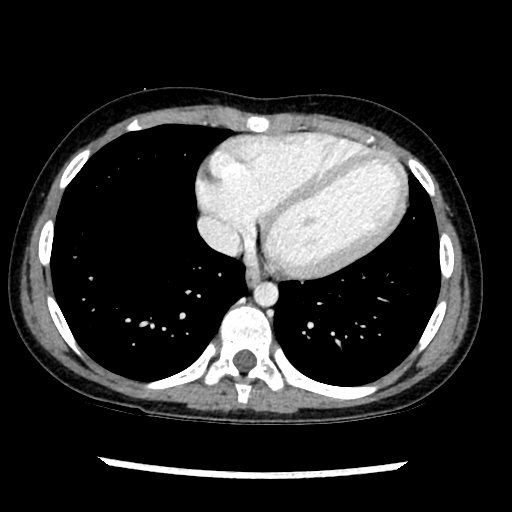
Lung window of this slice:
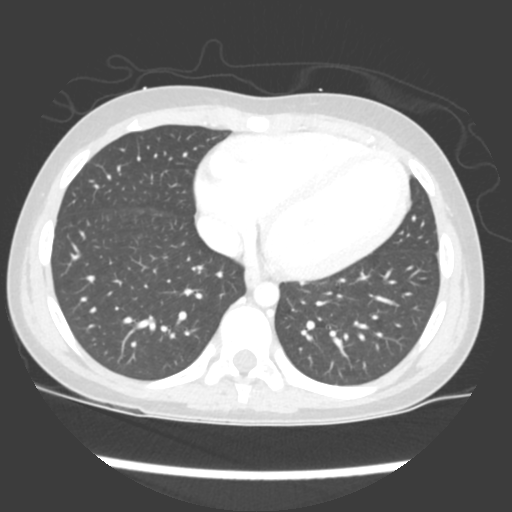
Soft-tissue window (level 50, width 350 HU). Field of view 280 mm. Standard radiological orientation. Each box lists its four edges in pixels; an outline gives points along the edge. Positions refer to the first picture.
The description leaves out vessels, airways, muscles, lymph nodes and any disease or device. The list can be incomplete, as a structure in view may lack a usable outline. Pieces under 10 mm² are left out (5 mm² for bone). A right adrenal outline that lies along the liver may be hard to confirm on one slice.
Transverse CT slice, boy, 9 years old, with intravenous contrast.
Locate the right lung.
Outline (166, 124) (229, 131) (203, 156) (195, 170) (193, 218) (199, 237) (212, 250) (232, 258) (243, 267) (245, 292) (225, 310) (203, 350) (186, 367) (160, 379) (135, 379) (105, 367) (78, 342) (56, 298) (50, 259) (56, 218) (64, 193) (84, 165) (121, 136) with a hole (150, 316) (156, 323) (153, 330) (148, 326) (135, 326).
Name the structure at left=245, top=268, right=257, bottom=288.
Esophagus.
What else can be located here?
Spinal canal: left=232, top=349, right=257, bottom=371
Left lung: outline (412, 177) (425, 191) (433, 211) (439, 265) (435, 304) (419, 338) (394, 367) (376, 379) (357, 385) (338, 385) (309, 377) (288, 358) (274, 328) (280, 284) (298, 282) (302, 286) (321, 280) (372, 253) (395, 232) (409, 210) with a hole (377, 295) (393, 303) (381, 302) (375, 298) with a hole (309, 319) (314, 323) (308, 331) (312, 337) (310, 340) (301, 334) with a hole (331, 329) (342, 341) (345, 356) (329, 335)
Heart: outline (304, 131) (331, 134) (391, 152) (405, 172) (407, 195) (399, 223) (375, 246) (330, 273) (294, 280) (256, 269) (217, 250) (203, 238) (197, 228) (200, 207) (196, 197) (196, 177) (208, 155) (232, 136) (250, 133) (283, 135)
Skeleton: left=38, top=221, right=53, bottom=263; outline (49, 297) (56, 303) (59, 308) (71, 333) (74, 345) (78, 352) (69, 345) (56, 327) (48, 307); outline (86, 150) (88, 151) (88, 154) (82, 166) (74, 176) (63, 187) (61, 187) (60, 182) (65, 169) (76, 156); left=128, top=120, right=140, bottom=129; outline (211, 344) (214, 347) (215, 351) (210, 356) (203, 372) (198, 377) (182, 384) (166, 388) (148, 387) (150, 384) (154, 382) (173, 376) (189, 367) (201, 356) (207, 347); outline (242, 307) (258, 310) (267, 320) (270, 331) (267, 356) (282, 380) (282, 386) (278, 389) (273, 389) (259, 377) (249, 377) (249, 372) (257, 364) (257, 358) (247, 348) (240, 349) (233, 355) (232, 363) (238, 371) (237, 375) (224, 373) (214, 383) (206, 382) (210, 369) (220, 358) (224, 341) (222, 337) (223, 322) (231, 311); left=236, top=384, right=250, bottom=402; left=248, top=117, right=267, bottom=131; outline (278, 349) (298, 372) (316, 382) (339, 387) (372, 387) (374, 388) (374, 390) (358, 398) (342, 399) (326, 396) (293, 385) (287, 380) (276, 361) (275, 354); outline (410, 160) (417, 162) (427, 172) (434, 187) (433, 194) (431, 194) (423, 186) (413, 173) (409, 165); outline (442, 302) (444, 302) (445, 304) (445, 311) (441, 323) (430, 341) (425, 347) (421, 349) (420, 340) (426, 326) (435, 309); left=440, top=234, right=454, bottom=276
Outer skin contour: outline (174, 86) (209, 88) (262, 98) (302, 94) (362, 98) (403, 115) (434, 142) (452, 169) (467, 202) (482, 270) (481, 313) (475, 337) (460, 365) (439, 388) (395, 413) (353, 421) (302, 425) (211, 423) (157, 417) (91, 399) (62, 384) (34, 358) (12, 318) (8, 270) (18, 221) (36, 178) (62, 139) (95, 109) (133, 92)